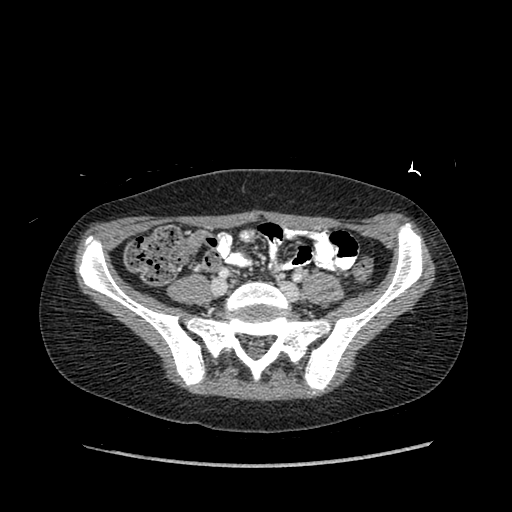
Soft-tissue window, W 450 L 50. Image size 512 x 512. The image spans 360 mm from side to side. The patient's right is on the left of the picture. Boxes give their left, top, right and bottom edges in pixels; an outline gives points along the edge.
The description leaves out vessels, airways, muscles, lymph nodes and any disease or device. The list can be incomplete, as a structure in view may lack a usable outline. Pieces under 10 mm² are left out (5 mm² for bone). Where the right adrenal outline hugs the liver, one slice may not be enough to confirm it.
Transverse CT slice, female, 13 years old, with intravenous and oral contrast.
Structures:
Small intestine: outline (222, 231) (228, 232) (231, 235) (232, 243) (230, 250) (234, 253) (247, 253) (252, 259) (252, 263) (250, 265) (236, 266) (229, 265) (224, 262) (218, 250) (217, 238) (218, 233); left=238, top=229, right=254, bottom=242; outline (264, 220) (285, 228) (303, 231) (347, 230) (358, 243) (357, 256) (345, 271) (323, 269) (311, 262) (272, 273) (268, 268) (270, 245) (256, 229) (257, 224). Large intestine: outline (167, 224) (178, 225) (184, 234) (197, 229) (213, 234) (216, 240) (215, 250) (221, 261) (219, 269) (211, 273) (197, 271) (197, 264) (208, 250) (203, 243) (195, 256) (184, 264) (176, 277) (168, 283) (149, 285) (138, 275) (131, 273) (123, 258) (127, 243) (136, 236) (145, 236) (154, 228); left=352, top=256, right=374, bottom=283. The bones are at outline (90, 236) (93, 241) (101, 244) (104, 260) (112, 279) (130, 299) (152, 311) (178, 317) (179, 326) (199, 346) (203, 374) (197, 383) (186, 384) (177, 371) (168, 344) (148, 321) (122, 303) (84, 282) (79, 267) (85, 249) (89, 245) (85, 242); outline (278, 317) (283, 317) (289, 322) (324, 321) (329, 325) (329, 329) (311, 341) (305, 347) (301, 357) (295, 361) (292, 361) (285, 351) (280, 350) (260, 372) (257, 379) (254, 378) (250, 367) (232, 347) (223, 347) (215, 357) (203, 338) (191, 330) (187, 323) (193, 318) (226, 323) (237, 318) (252, 324) (260, 321) (268, 322) with a hole (235, 332) (257, 335) (275, 334) (277, 339) (263, 356) (258, 360) (253, 360) (240, 347) (234, 336); left=227, top=282, right=287, bottom=310; outline (406, 224) (409, 224) (410, 229) (420, 238) (422, 262) (420, 275) (356, 332) (342, 353) (328, 383) (322, 389) (311, 387) (305, 375) (312, 352) (328, 338) (339, 319) (357, 315) (367, 309) (384, 294) (392, 282) (400, 257) (399, 232). Skin surface at outline (232, 168) (315, 170) (345, 176) (404, 196) (432, 220) (461, 274) (467, 299) (467, 321) (455, 362) (431, 391) (400, 407) (326, 427) (254, 434) (218, 431) (158, 419) (87, 392) (61, 374) (46, 351) (38, 310) (48, 268) (74, 224) (93, 208) (112, 200) (188, 176).